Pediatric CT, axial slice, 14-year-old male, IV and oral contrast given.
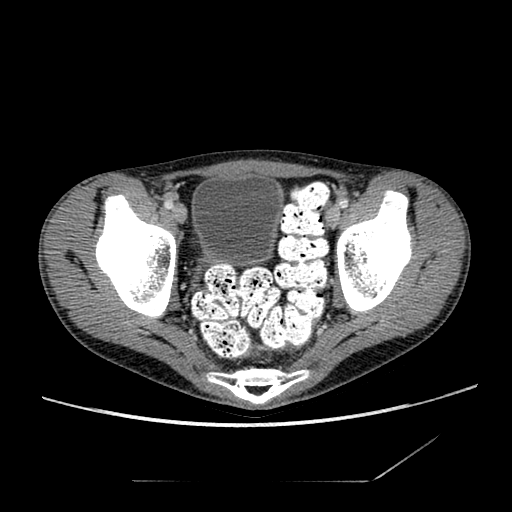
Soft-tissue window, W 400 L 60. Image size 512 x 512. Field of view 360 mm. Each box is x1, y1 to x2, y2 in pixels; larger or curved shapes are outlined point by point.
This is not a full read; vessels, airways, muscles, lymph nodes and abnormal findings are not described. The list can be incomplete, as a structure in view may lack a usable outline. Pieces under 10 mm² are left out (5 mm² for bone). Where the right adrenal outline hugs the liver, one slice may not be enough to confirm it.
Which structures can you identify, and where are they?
Large intestine: outline [314, 181, 324, 181, 330, 186, 324, 208, 329, 279, 324, 291, 323, 312, 310, 339, 295, 349, 275, 351, 263, 345, 255, 331, 239, 318, 204, 321, 194, 317, 191, 297, 208, 266, 231, 266, 238, 273, 252, 267, 270, 271, 275, 268, 281, 260, 278, 252, 283, 235, 280, 224, 284, 209, 291, 200, 291, 191]
Urinary bladder: outline [245, 175, 271, 178, 281, 187, 282, 204, 273, 249, 268, 259, 259, 263, 215, 263, 206, 254, 194, 226, 194, 192, 210, 178]
Rectum: x1=200 y1=319 x2=250 y2=359
Bones: outline [120, 194, 138, 218, 168, 231, 175, 241, 170, 296, 158, 316, 148, 316, 128, 307, 96, 259, 96, 244, 103, 232, 106, 216, 105, 203, 108, 197]; outline [252, 368, 274, 369, 286, 375, 299, 370, 306, 370, 308, 373, 304, 379, 293, 383, 277, 395, 262, 403, 254, 403, 240, 398, 225, 386, 208, 379, 208, 377, 212, 375, 211, 372, 230, 375, 240, 370, 249, 370] with a hole [300, 373, 303, 374, 301, 377, 282, 385, 279, 383, 280, 381, 277, 378, 279, 375, 291, 376] with a hole [215, 374, 236, 378, 236, 384, 230, 385, 218, 380, 213, 377] with a hole [268, 384, 270, 384, 271, 387, 260, 396, 248, 393, 244, 387, 245, 385]; outline [388, 190, 398, 192, 407, 199, 405, 219, 410, 237, 410, 258, 382, 301, 370, 309, 356, 311, 349, 306, 341, 288, 337, 243, 348, 227, 377, 215]
Skin surface: outline [251, 149, 305, 152, 420, 174, 442, 187, 458, 205, 467, 223, 471, 243, 469, 269, 459, 300, 444, 323, 426, 340, 396, 360, 338, 389, 255, 415, 179, 393, 118, 367, 84, 347, 68, 332, 52, 308, 38, 266, 38, 244, 44, 221, 59, 198, 79, 182, 112, 170, 209, 152]